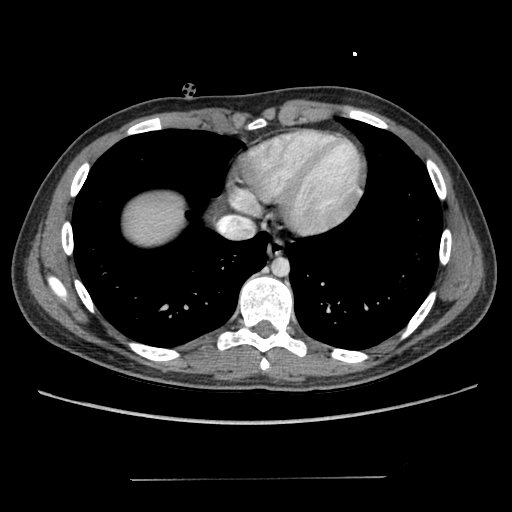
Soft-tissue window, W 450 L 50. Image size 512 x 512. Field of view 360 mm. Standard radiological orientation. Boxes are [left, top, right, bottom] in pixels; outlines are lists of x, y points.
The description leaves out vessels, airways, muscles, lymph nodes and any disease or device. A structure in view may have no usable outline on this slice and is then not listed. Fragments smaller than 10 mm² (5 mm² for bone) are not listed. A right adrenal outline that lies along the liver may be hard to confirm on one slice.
Transverse CT slice, 15 y, boy, with intravenous and oral contrast.
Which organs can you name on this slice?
Spinal canal, right lung, left lung, heart, esophagus and liver.
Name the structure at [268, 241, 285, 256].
Esophagus.
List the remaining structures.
Spinal canal: [254, 321, 274, 337]
Right lung: outline 169,129 203,130 235,138 242,145 223,170 219,194 209,196 198,212 188,197 171,185 147,187 129,196 117,217 122,240 138,250 165,248 191,227 188,213 193,214 204,228 232,242 249,240 259,232 267,233 269,238 265,246 265,264 241,284 235,308 224,323 183,343 159,347 124,334 103,315 92,299 74,259 72,214 76,197 90,170 105,152 129,136 with a hole 167,301 170,307 163,312 158,312 159,307
Left lung: outline 343,119 356,120 396,136 424,165 441,209 437,268 429,290 400,329 362,349 331,345 302,328 294,310 288,258 288,250 293,243 324,234 344,222 356,209 366,190 370,151 341,121 with a hole 326,301 331,304 330,314 325,312
Heart: outline 300,128 334,130 345,134 358,146 364,166 364,187 353,210 332,228 308,236 290,231 276,211 264,204 243,182 235,168 239,157 251,146 281,132
Liver: outline 149,191 177,192 185,202 188,219 168,241 144,247 130,242 125,237 121,228 121,218 123,209 130,200
Skeleton: outline 51,277 56,278 61,283 66,291 65,295 58,295 54,291 49,282 49,278; [61, 223, 73, 254]; outline 84,164 87,164 88,166 87,174 79,190 74,195 72,195 70,193 72,181 76,172; outline 76,280 81,283 89,295 93,311 91,311 85,305 79,296 75,287; outline 154,118 159,119 160,127 158,129 150,129 147,131 140,131 135,133 128,132 128,130 132,126 140,122; outline 133,343 155,348 172,350 178,355 175,358 164,361 151,360 134,351 131,346 131,344; outline 259,277 281,282 289,290 291,311 284,330 292,339 304,344 305,354 303,356 283,346 273,346 265,351 246,343 232,345 222,350 218,347 219,338 225,332 235,333 243,328 265,339 279,331 267,319 262,319 249,326 244,321 240,309 242,290 250,280; [248, 119, 265, 129]; [260, 358, 269, 369]; [332, 349, 366, 363]; outline 352,110 365,112 375,116 384,122 386,126 378,127 371,123 351,117 349,113; outline 431,293 434,293 435,296 428,312 420,323 409,334 403,337 403,334 408,328 410,320; outline 428,161 432,162 437,167 443,178 446,188 446,194 443,198 441,198 436,191 428,171; [440, 230, 451, 263]
Outer skin contour: outline 300,86 342,86 384,98 421,121 452,154 485,218 497,268 491,303 471,330 417,365 374,383 339,391 277,393 259,389 197,391 147,383 65,351 32,328 14,295 11,275 14,248 40,185 64,151 83,132 134,104 187,91 204,96 231,96